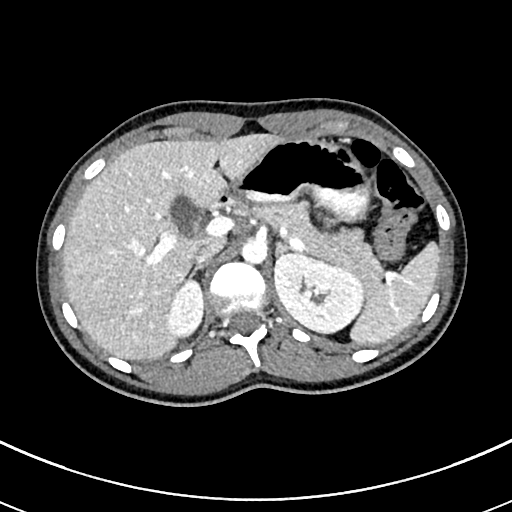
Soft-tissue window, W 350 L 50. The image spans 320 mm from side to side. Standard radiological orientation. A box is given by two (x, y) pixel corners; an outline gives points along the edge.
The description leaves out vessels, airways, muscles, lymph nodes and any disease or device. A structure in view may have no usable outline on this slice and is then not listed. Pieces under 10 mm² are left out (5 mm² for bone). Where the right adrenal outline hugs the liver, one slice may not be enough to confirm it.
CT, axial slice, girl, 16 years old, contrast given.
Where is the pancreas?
Outline (300, 200) (310, 204) (309, 221) (322, 232) (337, 233) (353, 226) (363, 229) (363, 241) (372, 247) (371, 251) (384, 272) (383, 286) (371, 299) (366, 301) (362, 281) (353, 272) (312, 256) (299, 237) (290, 236) (287, 238) (289, 242) (285, 241) (288, 230) (284, 225) (281, 224) (279, 231) (273, 233) (272, 228) (259, 221) (249, 208) (255, 204) (294, 203); 17.8 cm².
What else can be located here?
Spinal canal: outline (244, 311) (253, 312) (259, 318) (260, 324) (256, 329) (249, 333) (235, 333) (230, 328) (232, 317) (236, 313)
Liver: outline (247, 134) (274, 134) (283, 140) (271, 145) (237, 180) (223, 191) (218, 191) (207, 206) (195, 203) (184, 194) (174, 196) (168, 205) (169, 218) (183, 237) (196, 241) (211, 237) (169, 298) (165, 325) (177, 341) (175, 349) (164, 357) (147, 361) (126, 360) (103, 350) (81, 325) (63, 273) (68, 224) (88, 185) (120, 156) (141, 144) (220, 141); 98.6 cm²
Gallbladder: outline (180, 195) (185, 196) (197, 206) (207, 209) (213, 216) (206, 224) (203, 238) (192, 239) (187, 237) (180, 232) (173, 223) (170, 216) (170, 205) (172, 201); 5.0 cm²
Spleen: outline (432, 240) (438, 247) (438, 265) (433, 286) (420, 313) (406, 328) (388, 341) (371, 345) (355, 342) (350, 336) (350, 331) (366, 305); 17.3 cm²
Stomach: outline (286, 139) (311, 139) (342, 146) (354, 156) (364, 168) (371, 187) (371, 211) (365, 223) (350, 224) (337, 219) (304, 198) (291, 202) (246, 203) (232, 193) (232, 185) (272, 146); 30.7 cm²
Duodenum: outline (219, 193) (229, 196) (234, 200) (234, 203) (231, 205) (227, 204) (220, 208) (210, 208) (210, 203); 1.1 cm²
Small intestine: outline (313, 207) (331, 218) (338, 220) (341, 224) (332, 231) (326, 231) (318, 227) (314, 223) (312, 218) (311, 209); 1.7 cm²
Large intestine: outline (355, 137) (370, 141) (399, 165) (426, 198) (419, 220) (408, 233) (405, 257) (394, 265) (382, 263) (374, 252) (372, 231) (378, 221) (382, 203) (373, 194) (368, 172) (350, 150) (350, 143); 18.5 cm²
Right adrenal gland: (188, 261)-(209, 278)
Left adrenal gland: (275, 241)-(297, 258)
Right kidney: outline (190, 279) (196, 280) (201, 288) (203, 312) (199, 325) (195, 331) (188, 337) (184, 338) (173, 335) (170, 332) (168, 328) (168, 312) (171, 299) (175, 291) (184, 282); 6.4 cm²
Left kidney: outline (285, 253) (308, 256) (345, 269) (360, 281) (363, 303) (345, 326) (330, 333) (317, 332) (302, 325) (285, 308) (275, 285) (276, 263); 20.5 cm²
Bones: (52, 225)-(64, 249); (62, 303)-(77, 327); (84, 160)-(104, 178); (109, 357)-(130, 372); (171, 350)-(191, 362); outline (233, 262) (250, 265) (263, 279) (265, 287) (257, 307) (248, 307) (240, 304) (229, 311) (224, 311) (231, 304) (232, 300) (227, 296) (218, 295) (210, 290) (210, 284) (218, 269) (224, 264); outline (263, 325) (266, 332) (265, 335) (257, 342) (256, 345) (256, 352) (259, 360) (259, 365) (256, 365) (248, 351) (241, 344) (232, 343) (230, 341) (230, 338) (236, 334) (249, 337); (293, 329)-(309, 341); (352, 350)-(377, 362); (394, 148)-(413, 167); outline (434, 294) (437, 294) (439, 297) (437, 306) (431, 316) (424, 321) (422, 320) (423, 312); (436, 205)-(449, 229)
Skin surface: outline (292, 98) (333, 98) (374, 110) (419, 148) (449, 186) (465, 228) (467, 268) (459, 303) (444, 332) (429, 349) (403, 369) (377, 381) (332, 393) (254, 389) (209, 405) (177, 407) (128, 397) (92, 379) (71, 361) (54, 339) (44, 319) (36, 286) (40, 229) (50, 201) (67, 172) (117, 126) (155, 106) (183, 100) (264, 102)